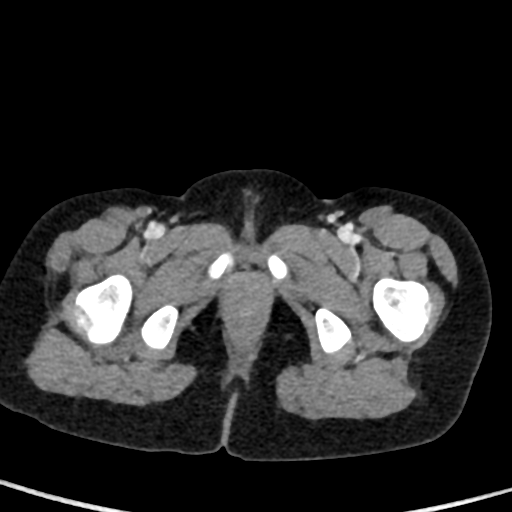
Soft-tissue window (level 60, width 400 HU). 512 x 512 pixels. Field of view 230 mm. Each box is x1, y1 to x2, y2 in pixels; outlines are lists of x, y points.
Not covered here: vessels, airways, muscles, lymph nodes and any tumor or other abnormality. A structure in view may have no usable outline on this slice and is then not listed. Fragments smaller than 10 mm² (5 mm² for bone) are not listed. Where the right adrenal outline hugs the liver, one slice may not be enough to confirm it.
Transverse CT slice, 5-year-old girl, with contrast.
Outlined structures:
| Organ or tissue | Where |
|---|---|
| Right proximal femur | outline [112, 276, 122, 276, 127, 280, 131, 288, 129, 306, 116, 337, 106, 343, 93, 343, 87, 339, 75, 318, 74, 302, 80, 292] |
| Left proximal femur | outline [383, 279, 414, 281, 423, 285, 426, 289, 431, 302, 431, 312, 427, 324, 416, 339, 410, 341, 399, 339, 387, 328, 378, 315, 374, 307, 373, 291, 376, 283] |
| Other bones | x1=142 y1=305 x2=177 y2=348; x1=210 y1=254 x2=231 y2=278; x1=268 y1=255 x2=286 y2=278; x1=315 y1=308 x2=350 y2=352 |
| Outer skin contour | outline [235, 169, 275, 170, 330, 196, 363, 186, 404, 190, 438, 202, 465, 225, 479, 248, 487, 271, 492, 300, 491, 328, 465, 405, 443, 434, 415, 447, 359, 457, 250, 461, 221, 453, 186, 455, 107, 445, 62, 433, 1, 409, 1, 266, 32, 225, 59, 202, 85, 192, 117, 187, 176, 192, 206, 176] |